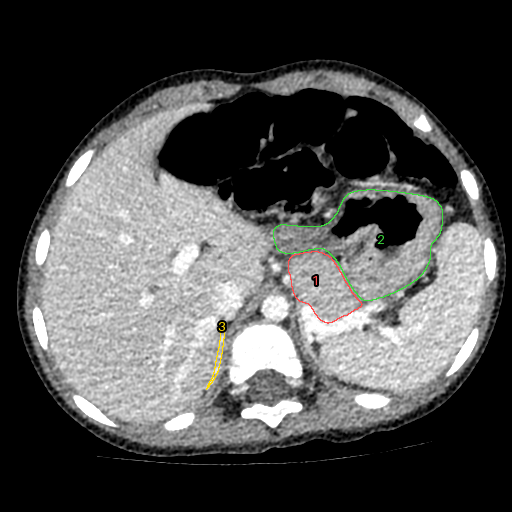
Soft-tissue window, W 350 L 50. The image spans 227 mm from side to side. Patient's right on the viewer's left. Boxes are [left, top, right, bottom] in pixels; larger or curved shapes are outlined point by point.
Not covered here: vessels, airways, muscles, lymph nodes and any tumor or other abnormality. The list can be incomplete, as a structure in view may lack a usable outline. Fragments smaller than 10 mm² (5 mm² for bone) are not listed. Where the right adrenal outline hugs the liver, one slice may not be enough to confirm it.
Axial CT, 5 y, boy, contrast-enhanced.
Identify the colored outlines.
1: pancreas
2: stomach
3: right adrenal gland
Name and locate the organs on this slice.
- Liver: outline 189,104 197,104 198,107 176,119 157,141 152,158 155,169 163,176 214,196 225,211 259,231 268,246 261,276 251,290 228,280 214,292 215,356 209,378 198,398 183,411 169,417 145,423 129,422 86,399 60,370 45,326 43,270 66,200 100,153 140,120
- Large intestine: outline 303,86 354,92 386,103 451,161 459,172 457,185 453,189 441,189 385,170 370,178 339,183 323,205 308,215 248,216 226,206 215,193 162,173 156,167 157,146 180,118 251,90 288,94
- Right adrenal gland: outline 222,322 225,322 225,327 220,363 214,379 206,389 214,371 220,339 218,326
- Spinal canal: [247, 369, 294, 404]
- Duodenum: [260, 225, 275, 249]
- Stomach: outline 366,189 427,196 436,200 442,209 441,230 431,244 430,259 423,273 405,287 372,300 363,300 357,295 336,260 324,249 284,253 276,248 273,238 273,230 280,224 320,226 327,223 348,193
- Pancreas: outline 311,251 322,252 331,257 351,291 361,302 360,307 327,323 320,320 307,303 299,301 295,297 288,272 288,260 294,254
- Left adrenal gland: outline 298,305 301,327 305,340 314,355 329,373 331,378 324,374 314,365 307,353 296,322 295,311 296,306
- Spleen: outline 454,222 472,224 479,233 484,249 486,291 477,320 448,368 428,385 405,392 357,385 333,375 319,357 320,347 333,338 353,332 371,329 386,336 396,330 402,323 402,303 437,276 435,243
- Bones: [32, 307, 47, 348]; [35, 230, 50, 264]; [66, 150, 92, 185]; [73, 395, 114, 425]; [165, 412, 194, 430]; outline 262,324 277,326 287,334 293,345 295,357 299,361 301,373 295,378 290,375 287,376 272,367 265,367 256,370 242,382 236,383 230,378 230,368 235,364 232,359 234,340 246,328; outline 282,400 297,402 302,407 297,412 289,412 285,414 274,427 270,426 259,418 244,418 241,415 243,410 246,408 250,408 255,404 273,407; [355, 393, 389, 408]; [414, 115, 430, 131]; outline 474,329 477,329 478,336 470,354 454,372 447,375 446,374 454,362 457,354; [461, 170, 478, 199]; [484, 239, 496, 279]
- Skin surface: outline 303,60 347,62 397,84 442,123 481,173 495,204 509,255 508,278 489,340 472,371 450,397 426,415 388,431 348,442 311,442 253,455 156,457 119,449 91,433 62,409 40,379 24,345 16,301 18,269 36,212 58,171 84,136 109,111 148,84 189,70 248,73